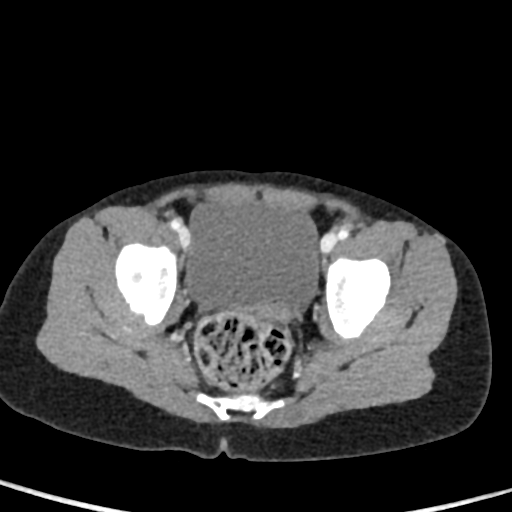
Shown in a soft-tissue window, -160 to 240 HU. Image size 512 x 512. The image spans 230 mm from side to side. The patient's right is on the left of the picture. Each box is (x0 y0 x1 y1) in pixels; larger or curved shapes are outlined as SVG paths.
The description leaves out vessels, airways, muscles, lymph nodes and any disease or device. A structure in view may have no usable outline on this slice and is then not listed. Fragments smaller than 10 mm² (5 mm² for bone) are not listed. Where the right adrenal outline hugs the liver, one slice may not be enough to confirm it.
Axial CT image, 5-year-old girl, contrast given.
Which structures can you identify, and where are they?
The urinary bladder is at outline M202 203L286 207L308 215L316 232L318 262L316 284L310 300L298 309L259 301L200 302L188 288L186 273L191 244L190 216Z. The rectum is at outline M221 309L269 320L287 332L291 343L288 360L280 373L264 387L251 392H228L210 382L199 369L193 350L196 324L203 316Z. Uterus and cervix at (233 303 291 322). The skeleton is at outline M130 244H141L151 248L163 246L175 258L173 297L162 319L152 325L146 322L141 313H136L130 308L118 287L116 261L122 249Z; outline M200 394L215 399H235L241 396H252L268 405L279 401H281L283 404L279 407L272 408L259 418H256L254 416L256 412L254 408L245 410L240 408L229 407L225 411L228 417L226 419H222L211 407L198 400V396Z; outline M340 258L357 261L377 259L386 266L389 275V287L383 305L356 337H343L339 334L334 328L328 311L326 298L328 269Z. Outer skin contour at outline M208 169L285 170L333 180L407 210L453 241L468 258L478 277L491 338L489 390L474 420L449 437L398 451L344 459L274 463L117 447L65 433L1 404V292L39 240L65 219L120 189L161 176Z.